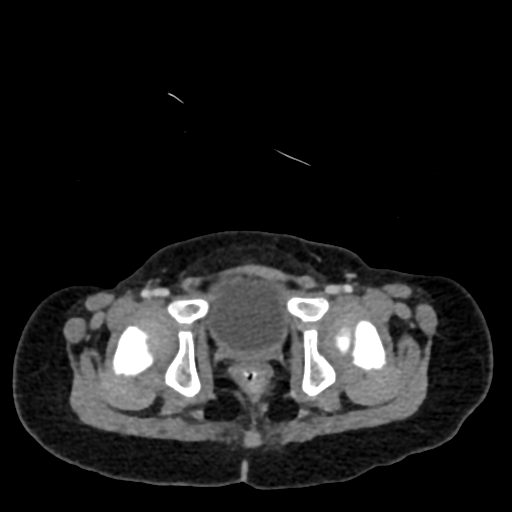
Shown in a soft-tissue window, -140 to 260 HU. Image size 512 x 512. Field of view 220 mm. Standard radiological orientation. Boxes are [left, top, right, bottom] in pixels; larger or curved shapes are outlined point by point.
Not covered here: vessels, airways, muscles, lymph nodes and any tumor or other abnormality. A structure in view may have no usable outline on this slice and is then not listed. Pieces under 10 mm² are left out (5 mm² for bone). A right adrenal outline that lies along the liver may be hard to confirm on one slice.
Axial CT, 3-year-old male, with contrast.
Structures:
| Organ or tissue | Where |
|---|---|
| Right femoral head | [113, 325, 153, 376] |
| Urinary bladder | outline 234,276 272,282 283,290 283,307 289,314 289,322 283,340 274,349 237,354 225,350 213,338 207,324 212,309 210,287 |
| Rectum | [228, 361, 272, 400] |
| Left femoral head | [332, 320, 386, 370] |
| Other bones | [166, 332, 199, 396]; [169, 300, 207, 323]; [288, 298, 327, 321]; outline 308,330 313,330 316,333 317,351 330,365 335,375 333,381 328,386 314,395 308,394 302,387 305,366 304,335 |
| Skin surface | outline 230,230 298,236 344,248 379,267 442,276 460,284 481,309 492,342 492,376 482,401 460,428 436,447 351,479 298,489 270,490 242,485 180,487 127,482 78,468 44,449 22,424 12,389 16,347 37,306 63,288 117,282 154,253 173,243 |